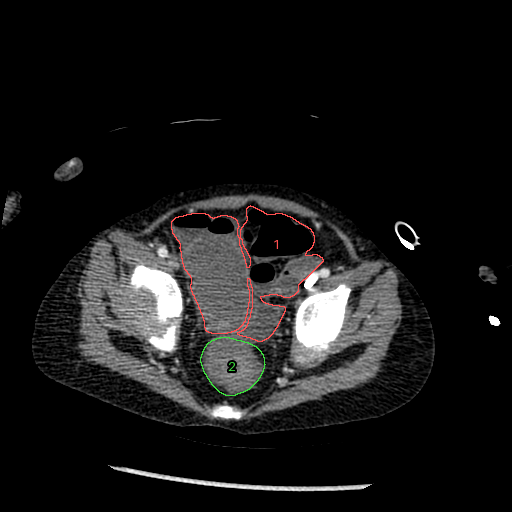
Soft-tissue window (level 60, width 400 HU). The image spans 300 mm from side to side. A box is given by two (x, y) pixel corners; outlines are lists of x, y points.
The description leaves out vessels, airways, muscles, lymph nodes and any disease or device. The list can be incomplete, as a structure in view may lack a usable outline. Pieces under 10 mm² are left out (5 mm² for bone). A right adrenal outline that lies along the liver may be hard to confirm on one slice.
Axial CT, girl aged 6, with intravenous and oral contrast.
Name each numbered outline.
1: large bowel
2: rectum
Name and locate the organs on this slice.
Large bowel: outline (250, 205) (267, 214) (285, 214) (310, 228) (314, 242) (305, 254) (317, 254) (323, 259) (298, 285) (294, 295) (260, 297) (266, 303) (285, 307) (273, 333) (262, 341) (237, 334) (246, 326) (252, 307) (252, 288) (248, 278) (249, 302) (243, 324) (227, 333) (205, 330) (190, 288) (191, 278) (182, 263) (180, 244) (171, 229) (171, 221) (178, 216) (191, 213) (205, 213) (213, 218) (227, 215) (237, 220) (239, 237) (247, 219) (246, 208) with a hole (240, 238) (250, 258) (248, 267) (239, 244)
Rectum: outline (220, 337) (248, 342) (256, 346) (264, 357) (264, 368) (258, 380) (249, 389) (235, 395) (225, 395) (219, 392) (207, 378) (200, 362) (206, 344)
Bone: outline (140, 265) (150, 269) (162, 271) (168, 274) (175, 281) (181, 294) (182, 308) (179, 315) (167, 317) (164, 322) (158, 319) (157, 297) (155, 294) (147, 287) (140, 286) (137, 288) (131, 283) (134, 270); outline (173, 325) (175, 326) (175, 337) (174, 344) (170, 350) (160, 349) (149, 340) (152, 336) (162, 338) (167, 329); (213, 406)-(240, 418); (295, 284)-(350, 350)
Body surface (skin): outline (228, 182) (282, 184) (318, 196) (352, 220) (403, 273) (427, 311) (435, 344) (429, 374) (411, 399) (370, 419) (245, 435) (213, 426) (176, 427) (151, 421) (57, 383) (40, 369) (32, 352) (32, 332) (38, 309) (64, 267) (99, 232) (169, 194)